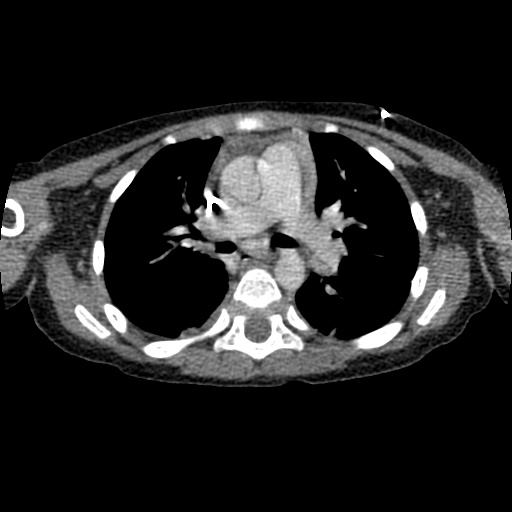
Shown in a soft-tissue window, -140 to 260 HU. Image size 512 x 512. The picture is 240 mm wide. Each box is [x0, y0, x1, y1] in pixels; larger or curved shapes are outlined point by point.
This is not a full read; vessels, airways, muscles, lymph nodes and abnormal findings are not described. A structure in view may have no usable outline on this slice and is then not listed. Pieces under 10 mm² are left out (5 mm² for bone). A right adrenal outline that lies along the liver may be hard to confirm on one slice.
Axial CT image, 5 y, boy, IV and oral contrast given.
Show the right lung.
Outline 214,138 219,145 205,174 198,205 190,204 185,181 180,192 182,220 156,236 170,247 148,262 158,262 176,248 195,252 203,258 220,262 226,288 219,302 199,324 186,325 175,335 157,333 129,318 108,289 104,270 108,225 118,201 156,154 174,144.
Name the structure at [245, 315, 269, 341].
Spinal canal.
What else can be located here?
Left lung: outline 313,133 344,136 378,162 401,188 417,233 418,260 403,304 379,327 347,339 333,332 324,333 311,325 295,299 297,291 313,274 322,279 335,276 347,253 339,234 350,220 340,204 336,202 319,211 316,208 318,176 310,143
Heart: outline 251,134 295,135 308,143 317,171 315,201 309,215 297,225 273,233 235,238 223,233 209,218 204,205 204,187 221,147 229,140
Esophagus: [236, 246, 259, 265]
Bones: [2, 199, 24, 236]; outline 78,305 82,306 104,327 110,333 109,335 101,338 85,326 76,315 75,309; [92, 241, 104, 273]; [104, 304, 125, 332]; [110, 170, 134, 201]; outline 223,309 227,312 229,316 229,321 223,329 216,333 206,335 203,337 198,337 186,344 176,353 167,357 154,357 147,354 144,351 144,348 148,344 153,342 182,340 195,338 203,335 217,321; [168, 138, 173, 142]; outline 273,315 279,315 282,323 300,339 302,344 301,349 295,347 281,347 262,358 254,358 243,351 226,349 223,347 216,348 214,346 217,340 221,339 231,329 236,316 245,317 243,334 247,339 255,343 264,342 271,334 271,321 269,318; [234, 269, 280, 308]; [238, 120, 261, 129]; [287, 306, 307, 329]; [327, 126, 335, 131]; outline 395,322 398,322 401,325 399,330 392,338 382,345 372,348 362,348 358,346 357,340 361,337; [368, 147, 393, 169]; [411, 202, 426, 233]; [411, 267, 427, 297]; [417, 289, 445, 325]
Skin surface: outline 258,100 347,101 377,106 449,136 483,160 495,172 510,208 510,293 483,308 453,339 405,367 336,382 268,387 179,384 129,375 61,349 43,333 23,307 1,297 1,207 22,165 62,144 138,118